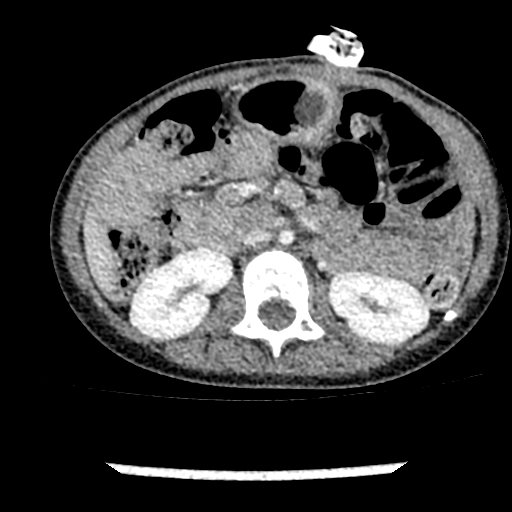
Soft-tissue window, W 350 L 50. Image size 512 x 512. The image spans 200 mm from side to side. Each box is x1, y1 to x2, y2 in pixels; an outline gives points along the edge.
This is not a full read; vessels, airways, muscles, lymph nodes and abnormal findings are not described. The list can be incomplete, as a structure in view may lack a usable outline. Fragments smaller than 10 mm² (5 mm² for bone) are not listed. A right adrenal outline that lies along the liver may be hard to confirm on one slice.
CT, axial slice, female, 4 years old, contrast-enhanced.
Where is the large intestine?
Outline [165, 205, 174, 206, 181, 212, 182, 221, 176, 235, 159, 250, 156, 264, 138, 282, 128, 302, 114, 301, 112, 299, 115, 281, 114, 257, 106, 231, 140, 222]; outline [197, 88, 214, 88, 219, 91, 223, 102, 220, 120, 235, 132, 237, 143, 233, 147, 217, 148, 188, 157, 175, 156, 162, 160, 144, 157, 136, 144, 136, 133, 142, 120, 163, 102]; outline [357, 88, 376, 88, 395, 96, 439, 134, 455, 167, 462, 192, 460, 202, 447, 216, 427, 219, 416, 208, 399, 204, 395, 191, 383, 175, 377, 197, 362, 205, 345, 202, 334, 190, 318, 182, 322, 170, 320, 156, 335, 140, 333, 127, 340, 98, 344, 92]; x1=411 y1=270 x2=460 y2=310.
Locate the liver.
At x1=83 y1=214 x2=113 y2=296.
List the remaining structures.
Small intestine: outline [240, 130, 300, 147, 307, 158, 319, 165, 316, 183, 334, 192, 348, 207, 356, 208, 386, 199, 415, 210, 422, 220, 438, 221, 450, 216, 468, 196, 473, 205, 474, 237, 465, 277, 462, 279, 449, 268, 412, 272, 407, 277, 363, 269, 332, 273, 313, 255, 308, 242, 310, 232, 298, 225, 277, 231, 248, 227, 237, 236, 231, 253, 210, 247, 180, 250, 174, 242, 182, 228, 184, 215, 177, 205, 170, 202, 163, 203, 137, 221, 107, 229, 101, 229, 90, 214, 90, 192, 104, 169, 126, 147, 131, 146, 142, 158, 152, 162, 186, 159, 236, 147]
Right kidney: outline [196, 249, 214, 250, 227, 256, 232, 263, 226, 283, 205, 296, 209, 302, 205, 317, 190, 331, 167, 339, 153, 338, 136, 329, 130, 321, 130, 310, 137, 287, 161, 265]
Stomach: outline [280, 74, 315, 78, 331, 86, 336, 93, 337, 108, 333, 121, 321, 139, 313, 145, 287, 143, 269, 137, 242, 122, 232, 111, 234, 97, 241, 89, 258, 79]
Spinal canal: x1=258 y1=297 x2=294 y2=329
Left kidney: outline [345, 272, 395, 278, 412, 285, 428, 307, 426, 324, 413, 336, 397, 343, 377, 343, 357, 334, 336, 312, 329, 295, 333, 278]
Bones: outline [274, 250, 289, 254, 301, 264, 308, 286, 308, 313, 323, 331, 315, 339, 285, 339, 277, 356, 274, 355, 268, 340, 261, 337, 251, 338, 232, 329, 244, 318, 246, 312, 243, 282, 247, 266, 264, 252] with a hole [270, 296, 281, 296, 296, 309, 293, 322, 280, 331, 268, 329, 257, 316, 258, 305]
Skin surface: outline [286, 55, 321, 55, 341, 66, 381, 69, 438, 98, 466, 118, 481, 137, 510, 204, 507, 209, 511, 241, 507, 262, 510, 261, 510, 267, 484, 313, 455, 345, 424, 367, 385, 383, 317, 391, 227, 389, 173, 379, 134, 365, 112, 352, 88, 331, 60, 287, 49, 241, 51, 212, 60, 182, 84, 143, 110, 118, 134, 102, 211, 66]